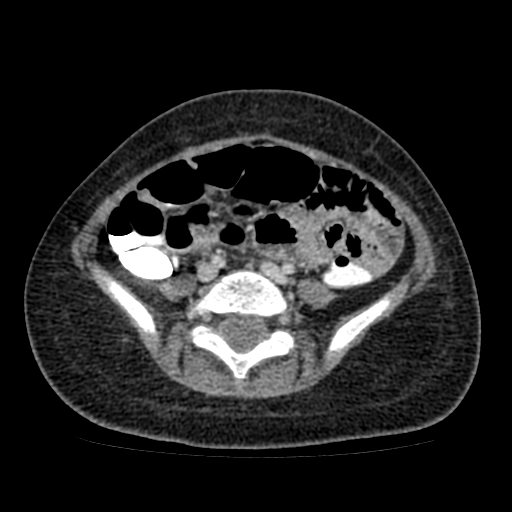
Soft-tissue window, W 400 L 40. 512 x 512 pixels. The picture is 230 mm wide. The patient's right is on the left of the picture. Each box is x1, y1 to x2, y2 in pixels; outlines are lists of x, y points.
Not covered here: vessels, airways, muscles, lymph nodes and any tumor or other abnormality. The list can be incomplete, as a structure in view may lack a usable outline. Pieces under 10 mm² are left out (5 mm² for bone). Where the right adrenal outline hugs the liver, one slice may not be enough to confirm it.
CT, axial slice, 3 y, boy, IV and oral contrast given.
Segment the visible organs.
Small intestine: outline [322, 164, 344, 166, 363, 175, 398, 208, 404, 224, 403, 245, 395, 261, 380, 275, 376, 276, 343, 251, 333, 255, 321, 270, 308, 275, 293, 263, 255, 257, 250, 253, 248, 230, 242, 224, 216, 219, 211, 214, 212, 204, 207, 198, 217, 193, 224, 193, 238, 203, 263, 209, 302, 204, 317, 188]; 24.6 cm². Large intestine: outline [239, 142, 282, 144, 305, 152, 319, 164, 317, 185, 303, 201, 275, 207, 246, 203, 225, 191, 211, 191, 196, 203, 209, 205, 207, 213, 211, 220, 239, 225, 247, 238, 243, 249, 215, 246, 209, 253, 200, 254, 171, 251, 159, 245, 179, 258, 178, 268, 169, 276, 152, 280, 127, 270, 106, 236, 109, 212, 116, 206, 120, 208, 123, 197, 152, 170, 191, 154] with a hole [187, 205, 190, 207, 181, 214, 164, 213, 167, 209]; outline [339, 254, 346, 255, 353, 262, 367, 269, 372, 274, 373, 279, 368, 283, 347, 288, 335, 288, 325, 285, 322, 280, 322, 274, 328, 268, 331, 260]; 35.2 cm². Bones: outline [110, 282, 114, 282, 146, 310, 151, 317, 153, 323, 154, 330, 152, 332, 149, 330, 146, 331, 140, 326, 131, 314, 114, 296, 114, 294, 109, 288]; outline [201, 326, 219, 336, 237, 354, 245, 354, 251, 351, 260, 343, 268, 340, 272, 334, 277, 331, 287, 333, 292, 339, 292, 345, 286, 353, 262, 358, 251, 365, 246, 370, 243, 377, 237, 377, 233, 370, 217, 354, 194, 342, 192, 333, 195, 328]; outline [234, 273, 252, 273, 268, 280, 278, 290, 283, 299, 285, 303, 284, 309, 270, 315, 242, 313, 238, 310, 216, 312, 210, 309, 197, 309, 201, 301, 224, 277]; outline [382, 300, 387, 300, 388, 303, 386, 307, 377, 316, 363, 327, 345, 345, 337, 349, 330, 349, 330, 346, 336, 333, 342, 326]. The skin surface is at outline [238, 89, 303, 91, 351, 108, 396, 140, 435, 188, 467, 254, 479, 301, 481, 326, 480, 352, 474, 377, 458, 405, 441, 420, 410, 433, 299, 449, 203, 449, 135, 437, 97, 425, 68, 406, 45, 379, 33, 355, 26, 330, 24, 290, 34, 252, 55, 213, 90, 172, 141, 126, 192, 98].